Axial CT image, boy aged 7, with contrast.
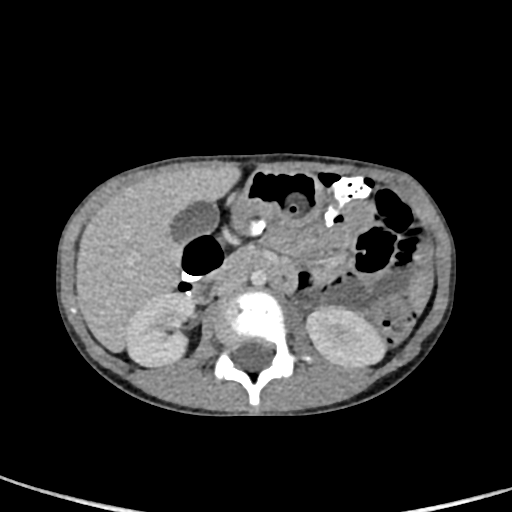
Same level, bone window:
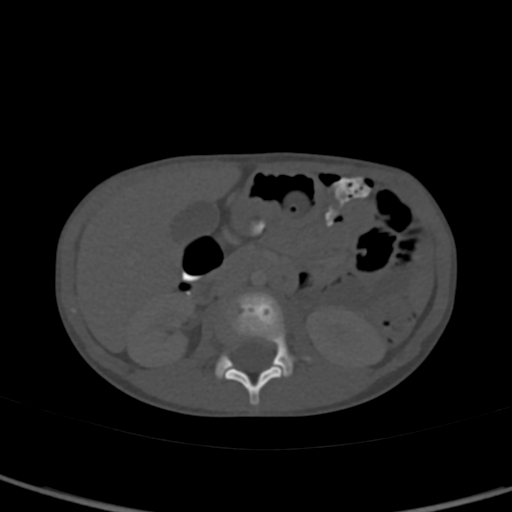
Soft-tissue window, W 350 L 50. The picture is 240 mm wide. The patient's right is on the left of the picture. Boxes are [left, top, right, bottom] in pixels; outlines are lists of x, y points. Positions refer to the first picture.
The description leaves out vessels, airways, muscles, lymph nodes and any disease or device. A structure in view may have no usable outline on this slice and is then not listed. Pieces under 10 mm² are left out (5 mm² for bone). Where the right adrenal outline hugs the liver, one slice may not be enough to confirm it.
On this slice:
The liver is at outline 222,167 235,168 239,173 228,189 217,197 185,201 167,220 169,239 178,252 175,285 143,302 129,318 122,349 118,352 109,349 89,328 78,302 78,254 89,221 110,198 135,182 169,172. Gallbladder: [169, 199, 218, 246]. Stomach at outline 261,168 304,172 314,176 322,191 322,203 316,217 305,225 289,226 271,217 251,215 246,221 245,234 238,232 232,224 231,208 250,175. The pancreas is at [223, 247, 270, 271]. Duodenum: [191, 274, 219, 303]; [266, 265, 296, 292]. Small intestine at outline 380,186 395,190 422,218 431,235 433,287 421,313 418,314 406,293 389,295 365,314 338,306 308,309 296,304 289,294 297,284 297,270 312,266 334,268 353,253 339,247 303,257 274,249 260,241 270,223 297,229 317,222 326,228 339,226 346,220 345,206 348,202 369,198. The large intestine is at [177, 234, 224, 294]; [247, 217, 267, 236]; outline 320,171 337,172 344,176 370,176 375,180 375,186 366,197 354,198 347,201 343,206 344,220 336,225 328,227 322,221 325,210 325,197 322,185 316,174; [370, 295, 416, 346]. Right kidney at outline 166,294 182,294 193,303 192,314 186,320 178,320 175,323 175,328 187,338 187,347 184,354 173,362 155,366 142,365 128,354 126,343 128,326 141,306. Left kidney at outline 321,309 350,311 369,322 384,343 383,357 377,362 359,366 338,365 322,357 312,343 305,324 309,314. Bones: outline 257,292 270,296 278,306 282,318 285,345 293,360 291,373 287,376 282,375 270,379 260,389 259,401 252,404 248,391 240,382 224,377 219,378 215,371 221,356 226,355 232,366 243,372 254,385 261,372 272,365 277,353 277,345 259,335 239,333 233,326 243,311 237,300 244,294. The skin surface is at outline 272,153 346,158 387,166 410,175 428,192 449,228 456,258 451,311 433,347 406,377 383,393 349,407 308,415 195,415 147,403 113,385 79,352 58,307 57,250 62,231 73,211 99,184 136,166 182,156.